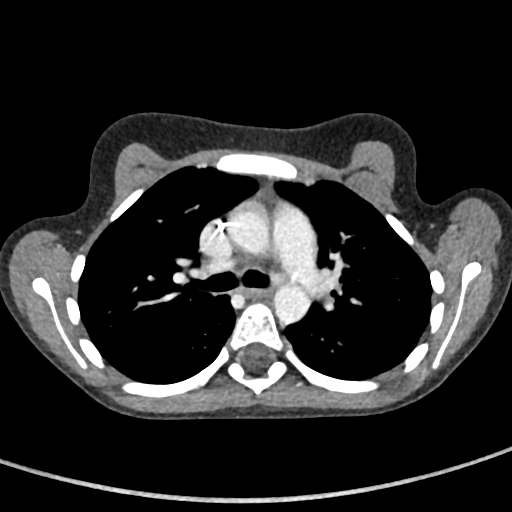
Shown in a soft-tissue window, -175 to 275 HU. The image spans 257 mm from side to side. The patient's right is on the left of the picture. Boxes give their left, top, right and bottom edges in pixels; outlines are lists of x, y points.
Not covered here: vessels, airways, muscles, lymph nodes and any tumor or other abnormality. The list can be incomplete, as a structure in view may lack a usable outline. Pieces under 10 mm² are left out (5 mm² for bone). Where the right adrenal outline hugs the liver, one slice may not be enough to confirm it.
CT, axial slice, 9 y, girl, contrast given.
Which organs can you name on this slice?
Spinal canal, right lung, left lung, thymus and esophagus.
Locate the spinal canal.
At left=242, top=342, right=272, bottom=373.
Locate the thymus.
Outline (258, 178) (267, 178) (273, 182) (272, 186) (277, 199) (275, 203) (270, 207) (263, 200) (254, 196) (261, 186) (257, 179); 1.1 cm².
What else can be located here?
- Right lung: outline (184, 168) (210, 168) (227, 176) (248, 178) (254, 182) (255, 188) (204, 223) (197, 234) (196, 255) (171, 256) (176, 267) (171, 274) (174, 289) (158, 297) (132, 300) (134, 306) (130, 314) (144, 306) (173, 300) (178, 302) (183, 296) (191, 302) (192, 290) (212, 298) (226, 296) (235, 317) (231, 331) (212, 361) (184, 379) (151, 383) (121, 371) (100, 352) (80, 312) (80, 281) (88, 255) (104, 231) (153, 186) with a hole (188, 202) (191, 205) (200, 202) (202, 205) (181, 216) (177, 204) (184, 209) with a hole (148, 273) (160, 279) (148, 282) (145, 279); 54.7 cm²
- Left lung: outline (319, 182) (338, 184) (366, 202) (419, 259) (431, 287) (427, 322) (409, 352) (394, 365) (361, 379) (335, 377) (311, 367) (301, 359) (286, 334) (287, 328) (301, 322) (313, 306) (326, 314) (335, 312) (337, 299) (344, 295) (344, 271) (353, 267) (344, 258) (344, 251) (348, 240) (360, 232) (347, 233) (339, 229) (339, 245) (334, 250) (332, 244) (327, 243) (328, 262) (321, 264) (320, 233) (310, 209) (297, 197) (280, 191) (283, 184) (308, 190) with a hole (350, 295) (364, 303) (361, 308) (347, 300); 41.9 cm²
- Esophagus: left=242, top=290, right=272, bottom=299
- Bones: outline (38, 277) (44, 279) (47, 282) (52, 296) (53, 306) (63, 332) (71, 346) (85, 362) (86, 367) (83, 368) (78, 363) (68, 348) (56, 326) (52, 310) (46, 299) (34, 291) (32, 287) (32, 282); left=66, top=298, right=79, bottom=324; left=71, top=255, right=84, bottom=281; left=79, top=339, right=103, bottom=367; outline (139, 189) (142, 191) (137, 199) (116, 218) (113, 220) (110, 219) (111, 215) (120, 204) (133, 192); outline (223, 348) (227, 350) (227, 359) (205, 383) (189, 389) (183, 393) (163, 397) (151, 397) (130, 393) (123, 388) (128, 383) (168, 385) (181, 382) (191, 378) (209, 366) (218, 357); left=216, top=154, right=296, bottom=178; outline (275, 362) (281, 362) (285, 366) (284, 372) (273, 383) (264, 388) (258, 394) (250, 387) (236, 380) (228, 371) (229, 367) (233, 363) (237, 363) (243, 370) (242, 377) (245, 380) (262, 378) (266, 379) (269, 376) (268, 370); left=230, top=304, right=281, bottom=349; outline (289, 350) (301, 363) (320, 374) (339, 380) (369, 381) (373, 382) (376, 385) (376, 387) (368, 391) (347, 393) (332, 391) (322, 386) (316, 385) (312, 383) (287, 357) (286, 353); left=386, top=214, right=413, bottom=243; left=405, top=344, right=427, bottom=371; left=430, top=271, right=444, bottom=293; left=430, top=303, right=444, bottom=332; outline (472, 262) (477, 262) (480, 265) (481, 270) (469, 281) (466, 286) (463, 295) (461, 311) (457, 323) (441, 355) (439, 363) (434, 368) (432, 366) (433, 362) (456, 316) (462, 289) (463, 269) (469, 263)
- Skin surface: outline (146, 112) (278, 128) (306, 126) (355, 113) (377, 114) (392, 120) (405, 131) (413, 145) (417, 185) (427, 199) (441, 200) (463, 190) (482, 188) (510, 201) (510, 296) (480, 342) (439, 386) (420, 399) (391, 411) (362, 416) (292, 419) (153, 420) (125, 415) (102, 405) (56, 368) (1, 304) (1, 240) (27, 222) (74, 209) (86, 194) (92, 154) (101, 135) (118, 120)